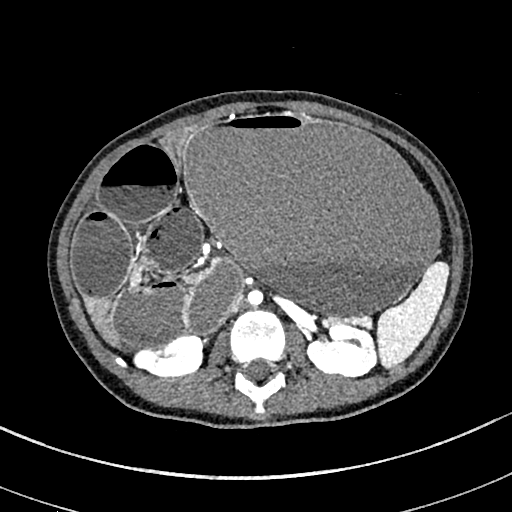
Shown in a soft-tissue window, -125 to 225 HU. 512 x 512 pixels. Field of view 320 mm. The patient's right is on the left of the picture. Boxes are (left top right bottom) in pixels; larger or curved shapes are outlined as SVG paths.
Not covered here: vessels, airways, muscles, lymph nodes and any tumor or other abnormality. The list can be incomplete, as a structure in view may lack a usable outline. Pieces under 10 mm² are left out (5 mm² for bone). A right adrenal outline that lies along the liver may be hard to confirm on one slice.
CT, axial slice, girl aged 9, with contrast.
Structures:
[{"structure": "vertebral canal", "location": ["(248 360 268 379)"]},
{"structure": "spleen", "location": ["outline M436 262H444L447 265V280L438 311L427 332L412 352L400 363L385 367L379 358L378 321L387 310L402 304L413 293L426 271Z"]},
{"structure": "stomach", "location": ["outline M316 120L354 126L386 143L419 179L437 212L440 235L433 259L398 298L372 312L347 316L322 313L294 301L260 280L217 237L196 209L186 188L184 146L200 128L289 131Z"]},
{"structure": "pancreas", "location": ["(322 316 372 329)"]},
{"structure": "duodenum", "location": ["outline M223 257L232 260L242 271L243 285L241 292L227 317L218 328L204 335L194 334L189 331L186 322L188 300L209 269Z", "(215 115 302 128)"]},
{"structure": "small bowel", "location": ["outline M140 144L159 149L173 165L178 177L176 200L198 218L202 227V245L197 259L188 268L173 273L158 271L150 266L144 250V240L151 223H122L129 234L132 263L117 294L126 288H142L161 281L179 283L185 288L186 325L185 333L163 345L122 351L109 344L94 324L72 275L70 249L80 219L98 208L95 193L103 174L119 156Z"]},
{"structure": "large bowel", "location": ["outline M197 123H201V125L192 131L182 144L181 171H179L171 157L160 147L157 141L161 136L169 132Z"]},
{"structure": "right kidney", "location": ["(134 336 202 376)"]},
{"structure": "left kidney", "location": ["outline M336 325L357 328L370 335L376 357L374 365L367 372L354 377H347L339 373H328L318 368L310 359L307 351L308 346L316 340L326 343L331 342L333 338L329 333V329Z"]},
{"structure": "bone", "location": ["(116 358 125 365)", "(231 310 284 361)", "outline M238 373H240L245 379L250 381L259 388L264 386L279 373H281L283 374L284 378V385L262 401L261 405L263 411L258 412L256 411V402L236 387V374Z"]},
{"structure": "body surface (skin)", "location": ["outline M239 90L316 92L374 112L421 141L453 180L471 233L473 258L467 305L459 328L443 356L431 372L403 396L337 421L259 429L211 428L157 419L134 411L94 377L70 345L54 306L47 253L54 220L72 185L89 162L124 132L190 100Z"]}]